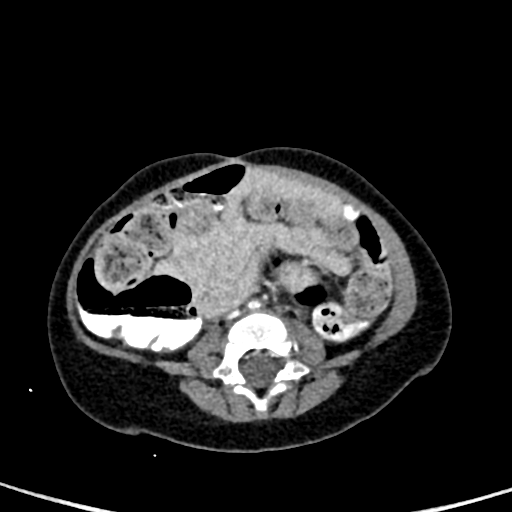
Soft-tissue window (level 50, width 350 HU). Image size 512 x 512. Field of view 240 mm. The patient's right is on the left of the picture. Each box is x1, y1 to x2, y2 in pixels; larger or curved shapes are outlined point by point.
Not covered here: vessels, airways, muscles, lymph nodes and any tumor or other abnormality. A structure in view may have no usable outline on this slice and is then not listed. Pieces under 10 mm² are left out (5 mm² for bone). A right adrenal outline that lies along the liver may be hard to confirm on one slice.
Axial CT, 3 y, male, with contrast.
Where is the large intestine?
Outline [233, 162, 245, 165, 246, 173, 233, 193, 226, 217, 223, 220, 214, 218, 202, 232, 178, 233, 170, 253, 156, 258, 147, 274, 167, 272, 191, 285, 193, 302, 203, 321, 197, 336, 175, 351, 160, 353, 129, 347, 120, 339, 106, 339, 89, 331, 76, 308, 74, 276, 88, 255, 92, 254, 96, 259, 98, 245, 109, 227, 122, 215, 137, 209, 189, 208, 190, 205, 152, 207, 145, 202, 171, 186]; outline [255, 190, 296, 200, 342, 218, 345, 216, 342, 213, 345, 202, 369, 214, 385, 242, 392, 267, 391, 295, 373, 323, 354, 337, 340, 342, 330, 342, 318, 335, 312, 326, 315, 307, 298, 306, 293, 302, 271, 271, 272, 259, 286, 256, 316, 270, 329, 290, 325, 301, 343, 304, 348, 278, 358, 267, 357, 245, 346, 251, 317, 225, 298, 226, 279, 221, 263, 223, 250, 219, 246, 214, 246, 201].
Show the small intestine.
Outline [252, 168, 276, 172, 337, 195, 342, 200, 339, 214, 324, 211, 300, 199, 255, 188, 247, 194, 243, 212, 250, 222, 257, 224, 282, 223, 299, 228, 319, 228, 349, 256, 353, 268, 340, 276, 313, 259, 286, 251, 272, 251, 263, 263, 259, 292, 228, 313, 206, 319, 196, 305, 195, 290, 188, 279, 171, 271, 153, 271, 153, 267, 159, 259, 172, 253, 177, 236, 202, 234, 215, 222, 223, 222, 233, 207, 236, 190].
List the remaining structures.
- Bones: outline [254, 313, 267, 314, 277, 318, 286, 331, 284, 340, 291, 343, 286, 355, 277, 354, 266, 347, 259, 349, 254, 347, 245, 351, 237, 360, 238, 371, 244, 379, 244, 382, 240, 385, 249, 390, 258, 400, 266, 400, 265, 409, 263, 410, 257, 409, 254, 402, 245, 394, 234, 391, 234, 388, 238, 385, 237, 383, 225, 383, 221, 377, 214, 376, 214, 371, 224, 359, 231, 328, 243, 318]; outline [289, 362, 292, 362, 295, 367, 302, 366, 308, 370, 298, 378, 280, 380, 278, 382, 282, 383, 285, 386, 285, 388, 282, 391, 271, 394, 271, 390, 279, 383, 275, 381, 277, 374]
- Skin surface: outline [269, 147, 308, 149, 347, 165, 377, 188, 418, 231, 435, 256, 449, 291, 452, 320, 441, 357, 427, 373, 371, 417, 322, 441, 289, 449, 254, 453, 207, 451, 121, 433, 97, 423, 66, 392, 54, 365, 48, 340, 50, 290, 70, 243, 102, 202, 133, 174, 154, 162, 195, 153, 234, 158]